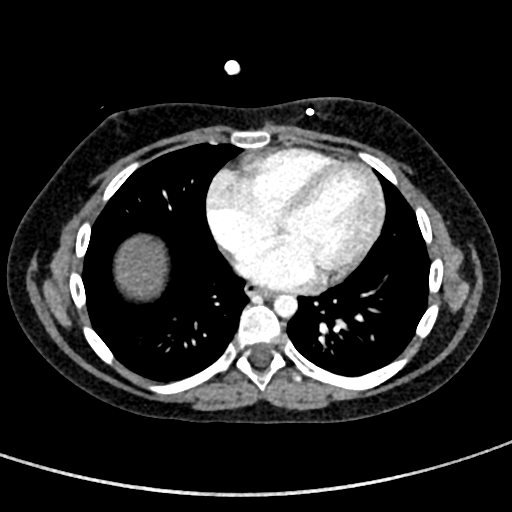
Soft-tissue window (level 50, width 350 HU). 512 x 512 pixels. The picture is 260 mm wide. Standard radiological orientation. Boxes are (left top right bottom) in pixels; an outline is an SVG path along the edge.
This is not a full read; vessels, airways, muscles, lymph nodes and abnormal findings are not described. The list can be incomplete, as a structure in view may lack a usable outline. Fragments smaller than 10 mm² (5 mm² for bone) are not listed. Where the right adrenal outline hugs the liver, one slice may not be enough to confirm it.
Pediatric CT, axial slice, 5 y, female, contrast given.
Structures:
Right lung: outline M197 144H230L240 150L212 177L205 194V219L218 251L231 271L243 281L247 301L233 336L216 359L191 375L160 381L127 367L94 329L82 279L84 258L94 223L126 180L156 158Z with a hole M141 230L161 235L169 244L174 260L173 279L168 290L157 303L145 307L123 302L113 288L109 272L116 246L129 234Z
Nipple region of the right breast: (110 112 126 134)
Liver: outline M140 233L160 240L167 254V274L163 289L159 295L147 300H135L125 296L116 283L114 273V259L117 251L126 240Z
Heart: outline M284 143L323 146L362 161L377 178L385 203L381 230L357 266L337 284L310 295L286 293L241 275L221 252L206 217L208 189L220 170L247 150Z
Esophagus: (245 282 261 296)
Spinal canal: outline M257 344H264L270 351V361L266 366L258 367L250 359L252 349Z
Left lung: outline M384 180L398 190L415 215L429 259L427 302L411 339L397 356L366 373L343 375L306 358L290 339L287 327L298 310L300 297L315 298L342 283L358 268L380 236L386 218Z with a hole M336 318H341L347 329L337 334L331 331L325 343L321 344L317 339L319 323L324 321L330 327Z
Skeleton: (70 274 85 306); (76 224 90 256); outline M85 328H89L92 330L110 351L112 355L110 362H107L102 359L90 345L84 333Z; outline M133 164L137 165L117 189L108 198L104 199V193L110 182L118 174Z; outline M231 344L234 349V355L225 369L215 372L207 379L192 387L174 393H160L152 389V387L154 386H166L173 384L202 372L215 363Z; outline M243 132H264L269 135V142L263 147L256 146L248 148L234 144L230 141V138L233 134Z; outline M275 354L280 355L284 364L272 373L268 381L264 385L263 389H261L237 365L238 360L243 356L245 357L251 369L253 368L259 371L264 370L272 362Z; outline M258 305L267 308L273 313L279 325V332L269 341H256L253 343H245L243 346H241L239 331L243 313L246 310Z; outline M288 341L296 351L309 362L327 372L346 378H358L394 362L401 360H405V362L394 374L377 385L365 389H348L321 381L305 374L286 353L285 347Z; outline M360 154H367L382 162L390 169L395 177L396 182L394 183L369 164L361 157Z; (416 208 431 242); (417 305 437 336); (429 259 443 291)
Outer skin contour: outline M315 97L365 100L400 115L453 171L489 227L500 266L497 304L477 348L447 382L413 403L353 421L317 424L189 422L147 417L110 405L73 384L38 352L21 328L8 296L5 280L8 253L18 225L33 200L67 156L94 128L118 111L152 104L188 102L253 107Z